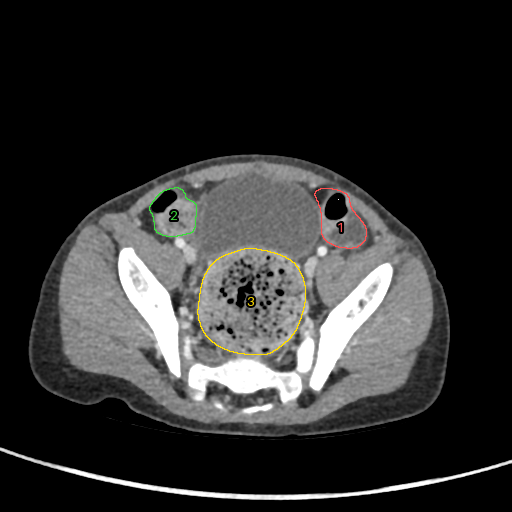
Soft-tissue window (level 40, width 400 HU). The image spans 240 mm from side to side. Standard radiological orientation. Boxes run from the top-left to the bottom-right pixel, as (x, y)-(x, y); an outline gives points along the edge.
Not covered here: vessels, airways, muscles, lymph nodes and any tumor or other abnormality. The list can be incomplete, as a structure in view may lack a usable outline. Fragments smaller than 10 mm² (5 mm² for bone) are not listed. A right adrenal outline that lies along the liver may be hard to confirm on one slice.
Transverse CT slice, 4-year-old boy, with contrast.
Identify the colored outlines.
1: small intestine
2: large intestine
3: rectum
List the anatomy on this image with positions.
Small intestine: outline (320, 188) (337, 189) (346, 193) (349, 197) (352, 209) (366, 228) (365, 240) (357, 247) (338, 247) (323, 238) (321, 234) (320, 208) (314, 195) (315, 191). Large intestine at outline (174, 187) (182, 189) (185, 196) (196, 204) (195, 227) (190, 233) (177, 236) (166, 236) (156, 232) (154, 229) (153, 217) (149, 210) (149, 206) (160, 192). Urinary bladder at outline (248, 168) (257, 168) (294, 182) (314, 201) (319, 213) (319, 234) (314, 246) (303, 256) (292, 258) (255, 246) (207, 258) (201, 254) (198, 226) (207, 195) (222, 182). Rectum: outline (244, 248) (267, 250) (290, 259) (298, 267) (305, 285) (305, 302) (296, 330) (281, 346) (267, 354) (244, 354) (224, 349) (205, 335) (198, 320) (200, 287) (207, 269) (219, 257). The bones are at outline (128, 247) (133, 249) (169, 295) (173, 314) (178, 324) (179, 376) (170, 370) (157, 345) (153, 330) (130, 301) (120, 281) (119, 255) (124, 248); (185, 339)-(189, 355); outline (241, 359) (256, 361) (273, 372) (281, 374) (296, 373) (301, 381) (299, 393) (294, 398) (284, 402) (281, 398) (280, 390) (276, 386) (261, 387) (248, 392) (237, 392) (223, 383) (208, 379) (205, 382) (201, 399) (196, 399) (195, 396) (200, 390) (190, 386) (188, 381) (192, 366) (200, 364) (209, 368) (216, 368) (230, 361); (215, 403)-(221, 408); (244, 404)-(271, 413); outline (306, 333) (313, 341) (313, 354) (309, 369) (305, 372) (300, 372) (297, 369) (298, 349) (305, 340) (307, 336); outline (384, 263) (390, 265) (392, 272) (382, 300) (352, 334) (322, 386) (317, 390) (314, 389) (310, 385) (310, 378) (318, 356) (320, 328) (330, 312) (373, 270). The skin surface is at outline (237, 154) (289, 156) (323, 166) (372, 196) (425, 248) (447, 300) (450, 346) (443, 385) (436, 399) (422, 413) (396, 425) (330, 437) (277, 440) (218, 438) (194, 435) (153, 421) (114, 401) (87, 405) (68, 403) (50, 393) (36, 379) (28, 353) (30, 327) (46, 270) (74, 227) (108, 200) (168, 172) (201, 160).